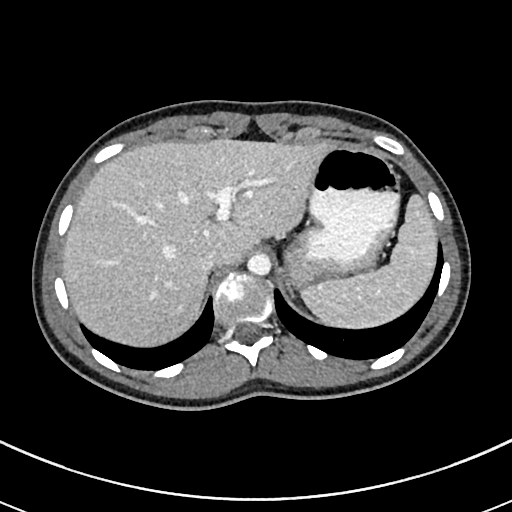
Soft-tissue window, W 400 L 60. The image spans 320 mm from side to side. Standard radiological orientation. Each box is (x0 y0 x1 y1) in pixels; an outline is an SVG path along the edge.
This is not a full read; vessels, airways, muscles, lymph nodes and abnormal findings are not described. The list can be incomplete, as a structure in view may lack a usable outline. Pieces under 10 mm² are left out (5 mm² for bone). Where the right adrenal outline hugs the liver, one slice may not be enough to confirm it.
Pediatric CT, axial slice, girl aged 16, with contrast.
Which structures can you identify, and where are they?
- Liver: outline M212 140L292 145L334 143L338 146L319 160L309 183L300 222L262 239L238 265L216 263L207 277L197 314L180 335L156 346L141 347L119 343L96 333L76 314L64 275L70 223L88 185L104 166L134 148L160 142L202 144Z
- Right lung: outline M208 303L211 305L213 323L207 340L196 351L180 361L158 369H139L123 365L97 349L85 335L87 331L99 338L129 348L144 350L159 348L183 336L198 321Z
- Spinal canal: (234 323 260 344)
- Left lung: outline M438 263L441 270L437 290L419 326L402 345L377 357L365 359L342 357L307 343L283 323L276 310L274 295L278 292L294 312L314 324L340 330L377 328L403 316L422 298L434 277Z
- Left adrenal gland: (281 268 294 296)
- Stomach: outline M339 147L373 152L394 171L399 180L397 221L372 270L327 282L310 283L297 290L283 261L284 248L294 234L314 225L308 214L312 178L323 156Z
- Spleen: outline M413 194H418L425 201L436 236L435 266L418 300L401 315L372 327H336L317 317L300 290L308 285L367 274L388 264L405 221L408 200Z
- Bones: outline M57 278L61 279L65 288L68 302L66 307H64L60 303L56 295L54 284Z; (58 206 72 234); (92 350 119 371); outline M114 144L121 145V149L117 153L102 161H95L94 159L96 155L101 150Z; (155 364 182 377); outline M230 273L236 276L245 275L250 278L242 280L240 282L242 286L243 295L240 299H235L232 301H230L224 294H221L216 299V292L218 290L219 284Z; outline M265 336H270L272 340L268 345L262 347L258 351L257 359L254 365H252L244 355L239 352L230 350L226 347V344L234 341L242 345L251 346Z; outline M267 300L271 302V311L264 319L257 322L245 319L247 317L260 316L265 308Z; (308 346 326 359); outline M399 349L403 350V353L399 359L382 368L375 369L372 367V364L376 360Z; outline M377 136H383L394 140L402 147L403 152L399 154L394 153L381 146L375 141V138Z; (428 192 443 219); (438 263 450 295)
- Skin surface: outline M197 100H306L334 104L387 121L418 148L455 201L471 260L469 292L461 318L449 339L427 362L398 381L354 395L329 399L262 395L213 409L183 411L147 405L103 389L71 369L54 352L40 329L32 299L34 249L54 192L88 147L117 124L156 108Z